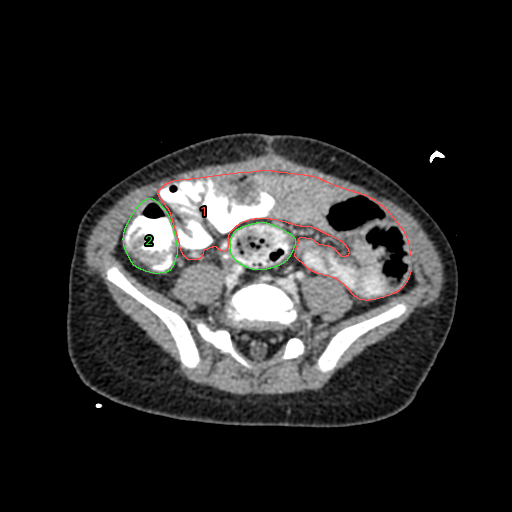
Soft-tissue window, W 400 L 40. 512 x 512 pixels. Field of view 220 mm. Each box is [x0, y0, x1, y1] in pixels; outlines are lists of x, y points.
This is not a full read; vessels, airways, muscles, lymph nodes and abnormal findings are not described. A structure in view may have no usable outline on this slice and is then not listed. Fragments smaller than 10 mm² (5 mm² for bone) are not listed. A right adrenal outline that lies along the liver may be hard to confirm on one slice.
Pediatric CT, axial slice, 2 y, boy, with intravenous contrast.
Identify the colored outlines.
1: small intestine
2: large intestine
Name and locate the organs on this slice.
Small intestine: outline 258,170 315,176 377,201 407,237 411,271 405,284 383,297 359,299 335,278 308,269 294,256 299,237 331,246 345,256 349,252 341,241 310,226 269,218 250,219 237,225 228,235 225,251 213,246 205,249 200,258 187,259 180,250 170,213 159,198 158,190 173,180
Large intestine: outline 147,198 154,199 165,209 173,227 177,255 173,266 166,272 153,273 136,267 130,261 123,246 124,228 135,208; outline 256,222 266,222 277,226 295,238 293,250 283,263 266,269 252,269 240,264 232,257 230,253 230,238 233,232 242,226
Bones: outline 113,267 115,267 140,293 153,302 174,312 183,320 189,331 199,358 194,367 189,367 183,363 176,341 169,328 161,318 143,303 108,279 107,272; outline 198,324 204,325 211,332 221,330 226,331 229,334 233,350 247,365 237,360 229,352 223,351 211,342 206,340 198,330; outline 260,283 278,288 286,295 292,303 291,308 296,314 292,321 281,323 279,321 271,320 249,320 247,318 236,320 234,318 236,309 231,302 233,296 245,287; [283, 338, 303, 358]; outline 398,304 402,304 405,307 404,311 401,314 397,317 380,323 359,335 343,351 337,359 335,365 331,369 323,371 320,368 318,364 319,359 332,339 339,332 347,327 373,318
Skin surface: outline 240,133 308,137 359,157 404,189 446,237 457,269 457,296 451,325 421,387 412,400 393,415 369,423 337,427 248,426 187,421 147,413 107,399 91,389 77,373 67,345 68,286 76,235 89,208 115,184 168,153 209,138